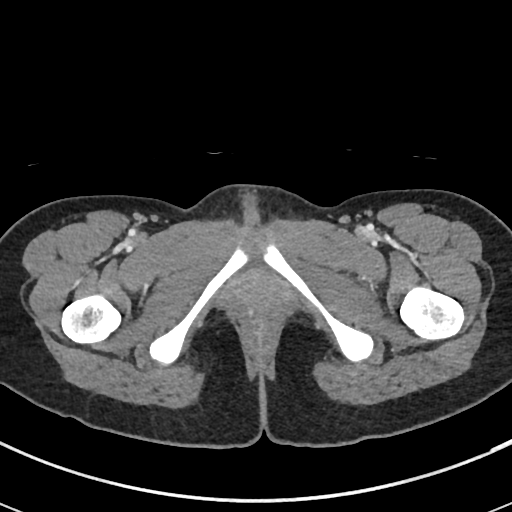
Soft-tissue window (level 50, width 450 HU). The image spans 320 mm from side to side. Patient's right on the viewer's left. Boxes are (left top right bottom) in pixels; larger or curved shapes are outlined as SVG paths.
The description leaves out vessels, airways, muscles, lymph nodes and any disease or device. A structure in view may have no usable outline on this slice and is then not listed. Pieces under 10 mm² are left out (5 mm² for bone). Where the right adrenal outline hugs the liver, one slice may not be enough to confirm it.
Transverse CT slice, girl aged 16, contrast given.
Anatomy:
Right proximal femur: (60 294 121 344)
Left proximal femur: outline M415 286H422L442 293L455 299L462 306L465 315L464 324L456 335L436 340L424 339L401 321L399 316L400 305L405 294Z
Other bones: outline M237 249L241 250L247 257L246 261L222 283L197 313L187 329L177 357L169 363H164L153 358L150 354L151 344L175 327L189 313L207 285L228 262Z; outline M270 245H273L277 249L286 263L299 276L332 317L355 330L367 334L371 338L373 346L367 357L354 361L344 354L334 332L318 307L264 259L267 248Z
Skin surface: outline M234 184L274 186L321 205L337 204L369 192L427 188L460 194L489 210L511 230L510 386L456 415L390 437L325 448L293 447L263 439L229 449L172 447L99 431L50 413L1 387L2 232L32 210L63 198L119 194L188 206L218 188Z